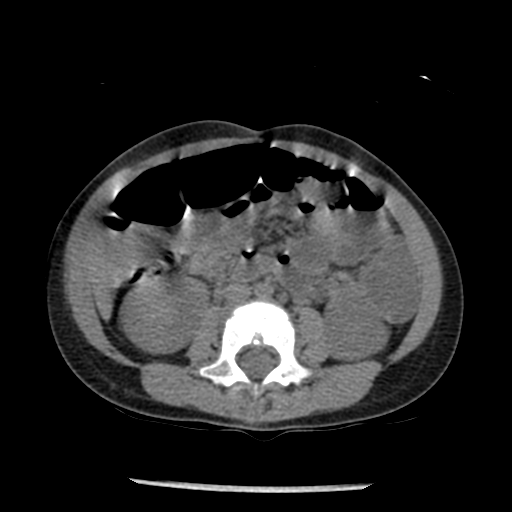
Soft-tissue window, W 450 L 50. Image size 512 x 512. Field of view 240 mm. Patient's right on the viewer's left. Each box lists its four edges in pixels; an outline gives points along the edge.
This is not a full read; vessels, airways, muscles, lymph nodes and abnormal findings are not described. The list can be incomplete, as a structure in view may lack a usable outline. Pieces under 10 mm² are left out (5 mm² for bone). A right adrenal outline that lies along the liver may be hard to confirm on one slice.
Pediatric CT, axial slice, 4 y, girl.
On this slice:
| Label | Position |
|---|---|
| Liver | left=90, top=234, right=113, bottom=319 |
| Small intestine | outline (279, 145) (327, 158) (383, 193) (397, 227) (411, 244) (416, 262) (419, 293) (415, 311) (409, 319) (392, 322) (385, 311) (362, 292) (356, 276) (344, 268) (333, 269) (322, 278) (317, 286) (319, 301) (307, 306) (295, 302) (267, 274) (244, 282) (232, 282) (182, 268) (178, 256) (178, 235) (187, 216) (227, 208) (244, 199) (261, 180) (272, 148) |
| Large intestine | outline (256, 142) (269, 144) (270, 148) (254, 186) (225, 205) (187, 210) (184, 218) (174, 225) (174, 251) (178, 266) (147, 273) (128, 285) (118, 287) (110, 241) (101, 228) (103, 217) (113, 215) (107, 208) (112, 197) (134, 177) (169, 160); outline (337, 271) (342, 271) (349, 274) (355, 280) (358, 290) (355, 291) (345, 288) (334, 292) (326, 298) (323, 298) (319, 292) (321, 284) (329, 275) |
| Right kidney | outline (168, 273) (201, 280) (207, 286) (209, 306) (201, 326) (185, 347) (172, 353) (155, 354) (137, 347) (128, 339) (119, 320) (119, 309) (127, 292) (139, 281) |
| Left kidney | outline (342, 291) (350, 291) (365, 298) (389, 322) (391, 337) (380, 352) (352, 362) (332, 361) (327, 356) (323, 336) (324, 310) (331, 297) |
| Bones | outline (252, 302) (273, 304) (287, 315) (294, 331) (293, 356) (307, 371) (298, 382) (290, 381) (286, 385) (276, 381) (266, 384) (263, 382) (281, 361) (279, 352) (268, 344) (259, 347) (245, 344) (236, 352) (234, 361) (246, 376) (247, 382) (236, 381) (228, 386) (200, 373) (202, 368) (214, 364) (219, 359) (226, 322) (234, 310) |
| Skin surface | outline (202, 120) (229, 122) (257, 131) (306, 124) (340, 134) (384, 162) (431, 211) (457, 259) (463, 288) (463, 317) (449, 364) (420, 397) (392, 413) (338, 429) (232, 431) (202, 423) (157, 419) (121, 409) (95, 393) (68, 366) (50, 327) (44, 293) (46, 260) (60, 220) (80, 191) (117, 156) (163, 130) |